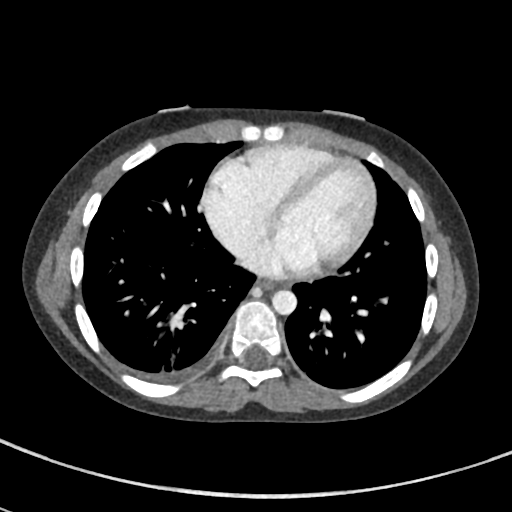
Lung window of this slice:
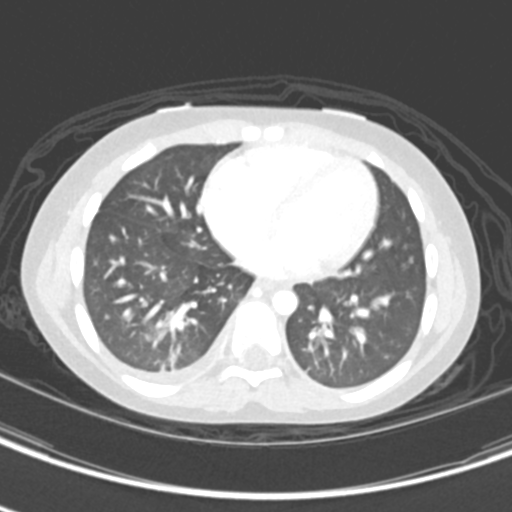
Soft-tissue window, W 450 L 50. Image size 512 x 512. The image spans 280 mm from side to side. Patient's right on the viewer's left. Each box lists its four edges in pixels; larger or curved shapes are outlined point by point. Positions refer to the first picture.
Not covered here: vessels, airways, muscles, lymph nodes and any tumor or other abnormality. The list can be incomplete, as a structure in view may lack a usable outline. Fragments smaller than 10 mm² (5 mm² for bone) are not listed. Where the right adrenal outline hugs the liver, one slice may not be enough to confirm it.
CT, axial slice, male aged 6, contrast given.
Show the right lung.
Outline (231, 142) (238, 145) (212, 167) (195, 210) (203, 217) (214, 240) (232, 258) (231, 263) (251, 274) (253, 282) (209, 348) (193, 362) (183, 367) (176, 366) (180, 353) (178, 344) (174, 349) (169, 348) (168, 366) (163, 363) (157, 371) (133, 367) (121, 361) (103, 343) (84, 300) (84, 255) (92, 221) (102, 201) (125, 174) (166, 148) (178, 144) with a hole (165, 197) (172, 207) (170, 216) (159, 204) (150, 201) (160, 201) with a hole (181, 203) (186, 207) (187, 218) (181, 216) with a hole (120, 257) (124, 263) (108, 273) (111, 260) (117, 261) with a hole (130, 293) (134, 294) (130, 300) (115, 301) with a hole (161, 299) (163, 304) (145, 321) (145, 315) with a hole (188, 301) (195, 301) (198, 305) (186, 315) (198, 322) (177, 332) (174, 339) (167, 332) (154, 348) (151, 344) (155, 323) (168, 311) with a hole (128, 307) (132, 313) (128, 321) (122, 315).
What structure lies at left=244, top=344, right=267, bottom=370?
Spinal canal.
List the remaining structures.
Left lung: outline (365, 162) (386, 171) (407, 196) (422, 229) (428, 291) (419, 333) (407, 355) (391, 370) (366, 385) (330, 389) (311, 380) (296, 365) (286, 345) (283, 323) (297, 302) (292, 286) (333, 272) (357, 249) (372, 225) (376, 191)
Heart: outline (278, 143) (312, 147) (351, 158) (362, 165) (373, 183) (375, 209) (366, 235) (352, 254) (326, 275) (295, 280) (259, 275) (237, 261) (215, 236) (206, 219) (202, 193) (217, 164) (243, 148)
Esophagus: left=262, top=280, right=284, bottom=292
Bones: left=70, top=248, right=82, bottom=285; outline (77, 305) (80, 305) (82, 307) (95, 332) (98, 346) (97, 351) (94, 350) (86, 341) (80, 329) (76, 317); left=83, top=193, right=100, bottom=225; outline (148, 144) (151, 144) (155, 148) (155, 151) (150, 156) (128, 169) (125, 170) (122, 168) (124, 162) (130, 156) (140, 151); outline (125, 375) (149, 383) (173, 386) (176, 387) (177, 390) (172, 394) (166, 396) (147, 396) (128, 385) (123, 379) (123, 376); outline (230, 366) (237, 366) (253, 372) (277, 368) (281, 372) (281, 374) (276, 377) (269, 377) (263, 379) (257, 385) (254, 386) (245, 378) (239, 376) (231, 375) (226, 378) (223, 378) (223, 372); left=232, top=302, right=279, bottom=356; left=242, top=127, right=259, bottom=139; left=264, top=127, right=282, bottom=140; outline (407, 361) (410, 364) (404, 375) (395, 383) (374, 396) (358, 402) (347, 401) (342, 397) (367, 387) (389, 373) (400, 364); left=367, top=152, right=383, bottom=166; left=408, top=189, right=424, bottom=220; left=422, top=295, right=437, bottom=333; left=426, top=244, right=438, bottom=276
Skin surface: outline (182, 106) (347, 112) (398, 135) (432, 164) (453, 194) (467, 223) (479, 282) (477, 311) (471, 331) (453, 361) (433, 381) (403, 403) (359, 419) (321, 423) (195, 422) (151, 415) (118, 403) (87, 383) (62, 360) (34, 319) (23, 288) (23, 256) (34, 221) (57, 183) (96, 143) (130, 122)